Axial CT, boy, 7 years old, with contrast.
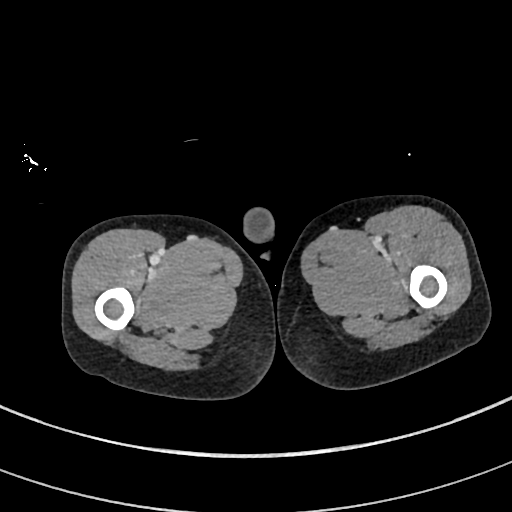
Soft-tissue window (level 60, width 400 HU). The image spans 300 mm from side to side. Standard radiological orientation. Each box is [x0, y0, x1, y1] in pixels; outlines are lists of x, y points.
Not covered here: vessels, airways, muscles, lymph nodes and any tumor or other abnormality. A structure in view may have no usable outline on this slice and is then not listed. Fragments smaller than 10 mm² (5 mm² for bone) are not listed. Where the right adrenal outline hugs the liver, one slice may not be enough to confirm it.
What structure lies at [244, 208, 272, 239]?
Gonad.
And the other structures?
- Bone: [94, 287, 134, 330]; [409, 265, 447, 308]
- Body surface (skin): outline 388,194 417,194 445,203 463,220 475,245 489,293 489,323 479,340 449,359 384,385 341,390 312,381 279,357 261,380 244,394 200,401 160,397 120,387 83,371 66,349 61,324 64,262 75,240 104,220 135,214 176,214 205,220 235,235 240,232 244,218 251,210 263,209 273,220 274,233 271,241 256,254 265,275 273,282 280,275 288,250 313,219 343,202